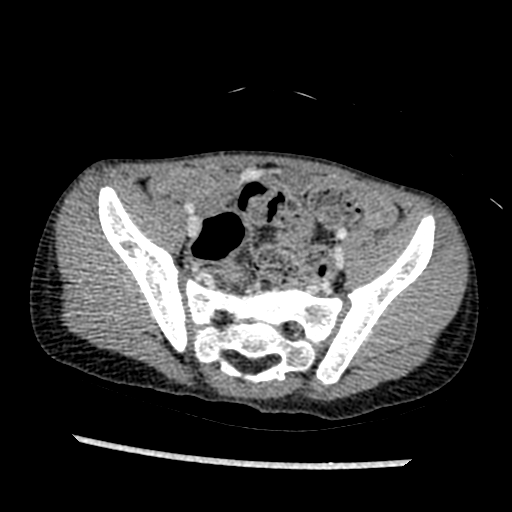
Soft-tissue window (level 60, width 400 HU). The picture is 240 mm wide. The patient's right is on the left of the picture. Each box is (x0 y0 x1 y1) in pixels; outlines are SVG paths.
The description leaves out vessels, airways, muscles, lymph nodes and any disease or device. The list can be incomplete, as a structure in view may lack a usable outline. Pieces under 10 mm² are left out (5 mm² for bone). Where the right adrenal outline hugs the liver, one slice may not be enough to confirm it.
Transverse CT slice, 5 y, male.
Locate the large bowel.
Outline M267 163L311 173L337 174L371 186L396 205L399 216L394 223L382 229L360 224H344L335 228L336 241L332 251L336 275L331 288L324 293H311L298 285L252 292L220 287L209 273L192 267L187 257V242L196 236L204 220L202 210L192 201L157 192L151 179L162 172L186 167L233 168Z; area 45.3 cm².
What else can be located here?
Bone: outline M106 186L115 192L137 228L171 256L177 270V287L185 316L186 344L181 351L174 347L159 326L137 280L103 232L98 201L100 190Z; outline M188 280L239 298L296 289L315 297L338 298L342 305L329 334L318 342L309 339L304 327L296 320L282 321L278 326L285 339L309 343L313 359L305 369L285 372L281 380L273 378L256 382L245 376H255L278 365L282 357L275 352L247 356L236 349L221 347L217 359L201 361L194 343L198 331L207 327L222 330L236 319V315L224 308H216L208 323L197 324L188 305Z; (221 361 240 376); outline M429 215L434 220V242L426 266L386 306L337 380L325 384L317 377V370L350 310L352 304L348 294L383 274L407 247L422 219Z
Body surface (skin): outline M220 150H263L324 158L422 190L441 200L453 213L465 235L473 257L479 293L475 337L458 372L445 385L420 399L357 417L327 420L265 413L232 403L112 383L52 358L34 333L29 292L42 231L65 188L83 170L102 160L165 158Z